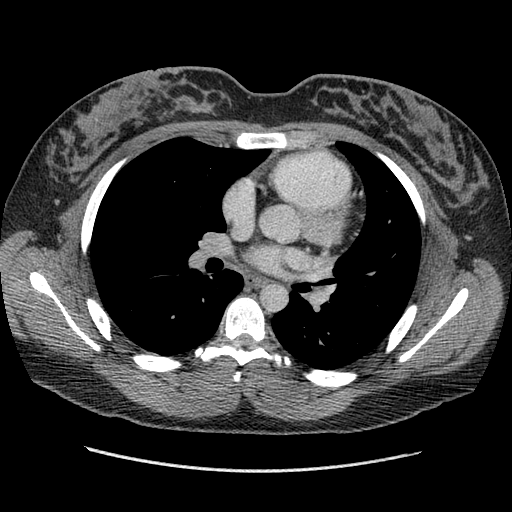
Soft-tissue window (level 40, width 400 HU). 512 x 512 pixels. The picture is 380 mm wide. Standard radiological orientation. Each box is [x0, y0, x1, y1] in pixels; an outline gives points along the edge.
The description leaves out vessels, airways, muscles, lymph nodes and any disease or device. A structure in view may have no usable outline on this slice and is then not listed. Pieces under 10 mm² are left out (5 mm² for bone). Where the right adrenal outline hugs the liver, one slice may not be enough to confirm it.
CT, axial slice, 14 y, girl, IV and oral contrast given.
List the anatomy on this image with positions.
Vertebral canal: [235, 334, 253, 349]
Right lung: outline 173,138 190,138 215,148 253,150 255,164 247,172 236,175 221,196 225,229 205,231 197,241 197,248 187,258 188,268 196,270 201,278 211,280 214,277 214,272 209,271 206,265 211,258 216,258 221,261 223,270 239,274 243,284 228,301 216,329 207,339 185,351 163,355 131,339 108,312 96,284 90,245 100,205 118,173 141,154 with a hole 159,273 172,273 173,275 148,279
Left lung: outline 339,142 366,150 382,162 402,186 417,215 419,262 407,302 395,324 380,341 348,363 321,369 300,360 280,342 274,332 274,316 290,301 295,284 308,285 308,290 298,293 316,313 323,304 328,304 338,286 331,281 336,276 333,270 336,262 349,250 364,226 368,209 364,183 353,163 338,148 with a hole 373,269 377,270 373,276 364,275
Heart: outline 315,147 341,154 355,169 365,194 364,221 353,242 323,271 291,279 276,277 247,264 235,252 223,220 222,199 238,179 273,155
Esophagus: [242, 266, 265, 287]
Right breast: outline 174,67 205,68 229,75 242,91 241,111 223,117 173,119 129,135 94,165 68,200 54,209 32,209 15,197 15,182 31,152 68,110 126,78
Left breast: outline 318,77 396,85 450,114 489,154 500,193 496,204 479,218 458,219 441,205 422,173 393,148 357,127 306,117 298,110 294,96 305,83
Bone: outline 32,272 37,272 44,277 50,289 59,300 59,302 73,322 85,335 99,347 98,350 94,349 74,331 69,325 59,306 49,295 40,292 33,287 29,277; outline 121,161 123,161 122,164 111,178 99,202 93,220 91,235 84,250 82,248 81,231 87,205 96,186 104,175 113,166; outline 88,300 92,300 95,302 107,316 109,322 109,339 107,339 100,332 92,319 88,309; [135, 355, 179, 371]; outline 224,346 232,347 237,351 241,349 248,352 260,347 269,355 269,357 254,358 243,364 240,364 235,358 228,354 220,354 218,356 213,356 205,360 201,357 200,354 196,354 196,350 199,348 201,348 203,353 207,347 220,348; [225, 298, 264, 340]; [233, 372, 239, 380]; [237, 133, 286, 148]; [275, 355, 280, 362]; [284, 358, 289, 364]; [307, 370, 354, 386]; outline 378,154 381,154 390,159 412,182 419,194 423,206 425,218 424,220 422,219 416,209 405,187; outline 411,306 414,306 416,309 413,321 399,342 388,351 387,347 392,330; outline 464,288 468,291 468,294 461,309 438,328 411,356 404,361 400,361 400,357 415,346 441,319 454,298
Body surface (skin): outline 169,66 216,68 249,90 262,93 283,92 318,74 375,78 426,96 457,116 475,133 493,162 510,217 511,272 510,293 497,338 479,379 469,393 407,421 372,431 252,435 159,429 104,417 65,401 32,378 10,326 0,281 1,218 20,168 40,135 73,103 124,76